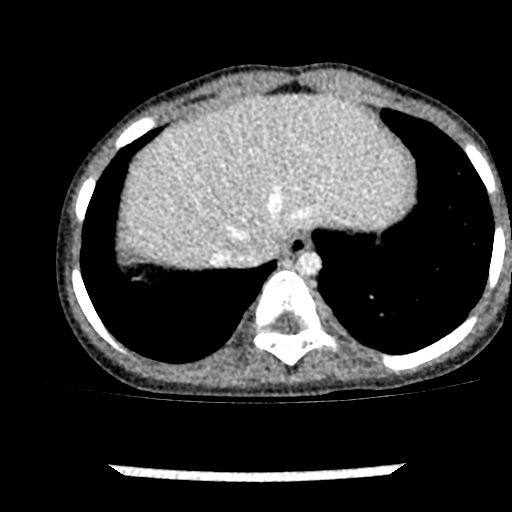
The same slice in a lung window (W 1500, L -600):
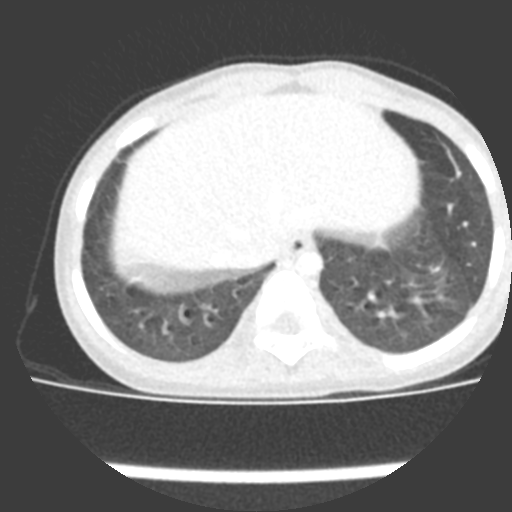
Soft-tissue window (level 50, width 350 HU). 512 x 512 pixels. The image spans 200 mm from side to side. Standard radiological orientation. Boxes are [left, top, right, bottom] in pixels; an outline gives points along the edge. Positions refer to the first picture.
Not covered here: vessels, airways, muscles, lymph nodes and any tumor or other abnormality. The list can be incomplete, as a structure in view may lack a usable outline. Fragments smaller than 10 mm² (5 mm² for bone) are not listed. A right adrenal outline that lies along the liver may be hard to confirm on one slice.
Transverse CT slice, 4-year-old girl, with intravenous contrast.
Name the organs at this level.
Right lung, liver, spinal canal, esophagus and left lung.
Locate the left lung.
Outline 386,110 434,126 465,155 485,189 493,222 487,275 477,300 463,319 444,335 418,349 402,353 383,351 363,343 338,318 318,285 324,260 314,238 315,234 321,234 369,248 387,249 387,236 404,224 420,205 418,160 406,142 384,120 382,115; 35.2 cm².
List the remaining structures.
Right lung: outline 149,134 152,135 127,158 121,186 117,190 109,250 115,272 128,284 140,284 165,294 193,290 227,278 235,280 267,264 273,265 229,336 216,349 188,361 155,359 123,343 98,314 82,276 82,232 94,191 119,153; 20.8 cm²
Liver: outline 270,95 323,96 347,102 361,110 398,146 409,163 414,191 408,210 395,222 376,230 329,226 302,229 290,235 276,255 250,267 179,268 157,263 120,262 116,249 118,219 128,173 138,154 158,136 180,124 239,100; 58.8 cm²
Spinal canal: [276, 312, 299, 335]
Esophagus: [288, 235, 310, 254]
Bones: outline 75,270 77,270 79,273 89,300 104,329 117,347 122,350 115,347 101,336 90,323 83,312 73,288 72,275; [75, 178, 94, 219]; [116, 118, 153, 146]; outline 287,270 294,272 302,279 315,304 320,329 332,338 335,344 334,347 324,344 312,348 292,364 258,347 254,341 261,332 295,335 308,327 292,309 285,308 264,325 259,326 256,321 256,311 266,284 273,277; outline 471,318 475,318 475,321 468,333 453,347 438,356 411,368 397,370 387,366 384,363 385,356 403,356 417,352 447,336; [466, 145, 494, 191]; [489, 228, 505, 286]
Skin surface: outline 323,62 356,66 417,90 457,114 479,138 510,207 510,211 506,211 511,229 511,282 507,299 510,307 495,334 474,357 452,372 387,390 312,397 199,397 154,393 121,382 102,368 80,343 68,322 58,289 56,253 60,220 68,190 81,164 129,112 172,86 236,65